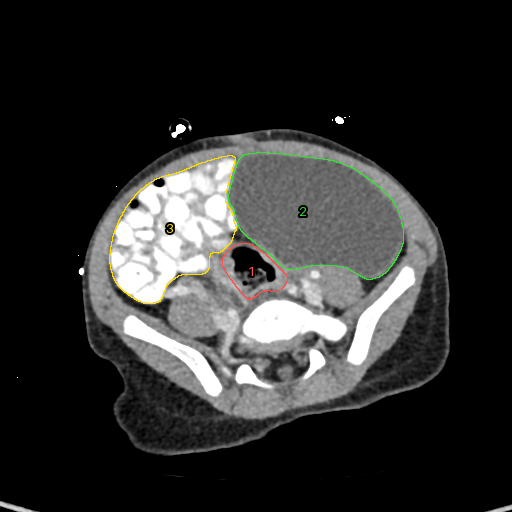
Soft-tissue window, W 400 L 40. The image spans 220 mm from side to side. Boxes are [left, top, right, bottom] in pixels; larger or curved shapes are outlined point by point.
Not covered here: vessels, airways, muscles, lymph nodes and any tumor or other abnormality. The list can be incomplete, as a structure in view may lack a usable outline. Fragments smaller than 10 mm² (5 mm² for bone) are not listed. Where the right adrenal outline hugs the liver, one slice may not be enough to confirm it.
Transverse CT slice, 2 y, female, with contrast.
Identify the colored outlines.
1: large intestine
2: urinary bladder
3: small intestine
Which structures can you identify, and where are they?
Small intestine: outline 227,155 235,157 225,193 225,201 236,226 231,242 222,251 210,254 209,268 205,273 182,274 173,279 160,301 143,303 128,295 115,282 109,263 112,236 127,204 141,188 156,178
Large intestine: [222, 243, 287, 299]
Urinary bladder: outline 256,152 334,160 354,168 380,187 397,207 403,227 401,249 388,270 379,277 366,279 346,267 335,265 288,269 248,238 237,224 228,202 228,193 238,159
Bones: outline 131,315 158,333 199,352 221,385 221,390 218,394 209,394 190,367 176,355 156,344 127,334 124,331 124,321; [236, 364, 270, 387]; outline 271,300 286,300 305,308 315,315 329,316 341,322 346,328 345,331 338,339 329,339 315,330 298,332 288,339 277,339 269,342 261,342 249,337 243,331 244,323 257,307; [304, 349, 324, 378]; outline 406,266 412,269 414,282 382,312 373,329 366,356 359,364 352,363 347,358 360,316 388,289 401,270
Skin surface: outline 263,129 300,130 342,144 386,170 423,207 439,233 447,263 450,324 447,358 439,372 426,383 363,407 304,417 234,447 181,455 148,453 134,445 120,427 115,412 118,377 88,338 82,298 82,265 88,243 100,217 118,192 180,140